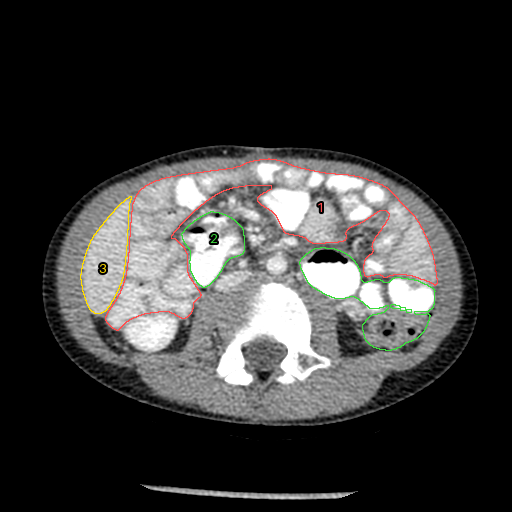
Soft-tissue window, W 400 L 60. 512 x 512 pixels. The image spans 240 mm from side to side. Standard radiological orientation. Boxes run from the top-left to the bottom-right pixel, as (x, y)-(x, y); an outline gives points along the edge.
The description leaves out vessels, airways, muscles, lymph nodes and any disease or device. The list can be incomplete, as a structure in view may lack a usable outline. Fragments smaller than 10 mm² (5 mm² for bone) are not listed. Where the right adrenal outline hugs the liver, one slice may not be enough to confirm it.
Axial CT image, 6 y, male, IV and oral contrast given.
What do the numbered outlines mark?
1: small intestine
2: large intestine
3: liver
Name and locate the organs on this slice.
- Liver: outline (129, 196) (131, 199) (123, 277) (107, 309) (101, 313) (94, 313) (89, 309) (82, 291) (80, 274) (84, 256) (93, 235) (114, 209)
- Small intestine: outline (268, 158) (320, 172) (359, 176) (387, 187) (423, 229) (433, 254) (437, 283) (434, 285) (405, 274) (387, 277) (364, 275) (364, 260) (372, 252) (372, 242) (389, 215) (385, 210) (350, 227) (343, 241) (312, 243) (304, 237) (285, 233) (276, 216) (257, 201) (260, 194) (271, 188) (270, 185) (246, 185) (224, 190) (207, 200) (171, 236) (184, 247) (188, 274) (201, 294) (193, 303) (191, 313) (185, 318) (168, 311) (145, 313) (130, 319) (118, 330) (112, 328) (105, 316) (125, 278) (132, 203) (138, 191) (161, 178) (232, 168)
- Right kidney: (124, 315)-(177, 351)
- Large intestine: outline (210, 211) (225, 214) (242, 227) (244, 251) (242, 254) (230, 258) (217, 277) (209, 285) (202, 287) (196, 282) (190, 271) (190, 251) (184, 243) (181, 233) (190, 223); outline (320, 247) (334, 248) (349, 255) (357, 264) (364, 282) (374, 279) (388, 282) (394, 277) (401, 277) (432, 287) (435, 291) (433, 307) (428, 311) (414, 312) (430, 315) (424, 331) (395, 349) (385, 350) (370, 345) (364, 338) (362, 324) (370, 315) (383, 312) (388, 306) (369, 308) (353, 296) (334, 298) (312, 287) (299, 261) (312, 249)
- Skeleton: outline (271, 282) (288, 287) (301, 299) (310, 322) (309, 346) (316, 354) (327, 358) (329, 365) (314, 369) (302, 380) (295, 378) (290, 383) (282, 383) (277, 379) (285, 373) (280, 364) (288, 349) (273, 336) (263, 333) (240, 346) (243, 369) (251, 375) (252, 380) (246, 385) (228, 383) (217, 371) (222, 355) (235, 334) (248, 325) (249, 317) (253, 315) (255, 296) (260, 292) (261, 286)
- Outer skin contour: outline (211, 145) (308, 147) (353, 154) (393, 170) (430, 196) (459, 232) (477, 282) (475, 324) (465, 347) (451, 366) (424, 389) (398, 403) (361, 417) (317, 427) (240, 425) (174, 413) (122, 395) (78, 367) (54, 337) (43, 304) (43, 266) (56, 228) (74, 203) (104, 180) (167, 154)